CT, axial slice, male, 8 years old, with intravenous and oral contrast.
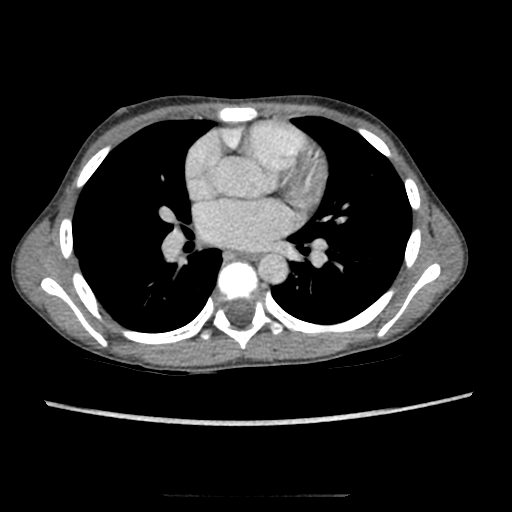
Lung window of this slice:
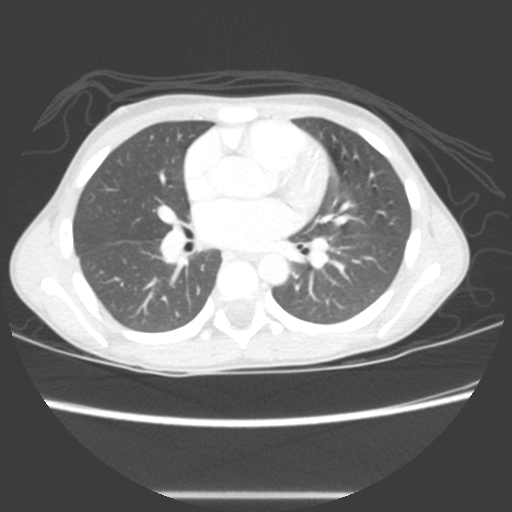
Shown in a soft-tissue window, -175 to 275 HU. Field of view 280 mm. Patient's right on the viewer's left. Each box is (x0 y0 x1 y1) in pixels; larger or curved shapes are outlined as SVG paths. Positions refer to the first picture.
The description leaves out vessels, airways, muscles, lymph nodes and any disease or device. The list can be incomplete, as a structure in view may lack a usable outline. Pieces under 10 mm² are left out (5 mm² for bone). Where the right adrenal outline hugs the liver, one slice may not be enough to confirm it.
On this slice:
[{"structure": "spinal canal", "location": ["(226 299 255 325)"]},
{"structure": "right lung", "location": ["outline M174 120H208L213 124L185 152L183 181L189 201V220L179 219L167 205L162 204L157 209V215L171 226L159 245L161 259L175 266L172 282L195 252L213 248L221 253V262L211 292L191 320L167 331H138L117 321L86 280L74 250L72 221L86 183L117 146L147 126Z", "(185 229 192 238)", "(185 242 193 251)"]},
{"structure": "left lung", "location": ["outline M306 116L340 124L356 132L382 154L402 182L411 209V230L395 277L373 302L352 317L336 323H315L296 317L272 295V289L283 284L290 275L298 276L292 269L294 262H308L316 269L328 262L344 273V265L328 256L331 248L324 237L306 241L303 244L306 253L289 239L318 210L331 168L323 147L293 122L295 118Z with a hole M328 213L350 217L339 225L331 220L315 221Z"]},
{"structure": "heart", "location": ["outline M263 119L288 122L323 149L328 176L317 209L300 228L264 246L196 247L185 177L189 149L212 129Z"]},
{"structure": "esophagus", "location": ["(232 251 254 259)"]},
{"structure": "bones", "location": ["outline M47 277L51 278L61 287L80 311L88 324L103 338L106 342L105 345H102L82 325L74 311L64 300L59 296L49 294L42 288L41 282L43 279Z", "(59 220 72 256)", "outline M76 274H79L82 277L91 290L95 299L96 309L99 317L95 316L86 307L75 290L73 278Z", "outline M104 148L108 149L105 156L90 176L81 185H78L77 179L84 166L93 156Z", "outline M210 298L213 304V308L210 315L199 330L190 337L175 342L148 344L130 339L126 335L127 332H138L148 334L165 333L181 328L191 322L202 311Z", "outline M259 303L262 306L264 315L269 319V321L263 323L249 338L245 344V347L243 348L236 340L220 329L214 323L216 313L218 311H222L229 323L228 327L231 330L239 332L251 329L253 327L252 320L255 314V310Z", "(219 262 256 298)", "(220 107 256 121)", "outline M268 292L272 299L286 313L298 320L320 326V329L312 333H306L302 331H297L293 328L286 326L266 307L265 298Z", "(272 323 281 334)", "outline M388 292L391 293V296L387 303L381 311L368 323L354 330L343 332L334 330V326L342 324L355 317Z", "(360 129 389 155)", "outline M435 263L440 268L438 276L430 282L424 284L412 296L404 310L386 332L381 336L378 335L379 331L383 326L391 320L400 310L411 289L421 277L424 271L429 266Z", "(405 180 420 208)", "(405 230 420 266)"]},
{"structure": "skin surface", "location": ["outline M175 95L225 98L312 95L345 102L370 113L402 143L461 231L467 249V263L461 279L433 312L403 337L381 347L317 363L248 367L213 373L157 372L101 357L73 344L43 320L17 291L12 278L14 251L56 192L81 146L105 119L126 106Z"]}]